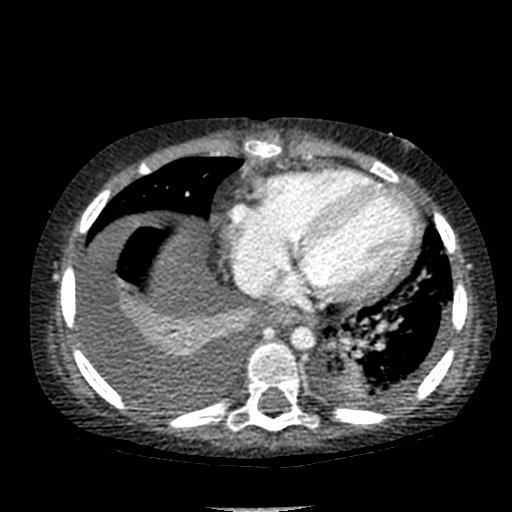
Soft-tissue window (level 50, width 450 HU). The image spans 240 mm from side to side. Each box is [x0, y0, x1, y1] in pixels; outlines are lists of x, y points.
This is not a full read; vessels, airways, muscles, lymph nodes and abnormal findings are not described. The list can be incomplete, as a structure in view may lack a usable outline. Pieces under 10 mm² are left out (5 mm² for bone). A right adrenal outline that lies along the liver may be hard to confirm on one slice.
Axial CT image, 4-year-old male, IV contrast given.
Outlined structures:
Right lung at outline 192,156 233,157 242,162 216,190 206,217 167,209 146,210 121,216 92,237 88,236 90,228 109,201 126,186 174,160; [117, 227, 167, 283]; area 16.0 cm². The heart is at outline 296,164 333,164 359,170 395,187 414,203 421,217 421,239 414,261 400,278 364,299 325,307 271,305 248,297 232,284 222,267 219,250 222,221 230,203 240,190 257,178; area 51.9 cm². Vertebral canal at [260, 390, 286, 412]. The esophagus is at [270, 310, 301, 324]. Left lung at outline 430,224 439,234 449,258 452,299 433,347 418,370 387,389 375,388 367,382 359,360 368,350 379,345 375,338 378,329 358,319 358,312 390,292 405,276 418,254 424,230; area 18.7 cm². Bone at [61, 269, 75, 325]; outline 76,352 80,352 83,355 96,372 117,394 122,404 122,407 117,407 113,405 101,396 90,385 78,367 74,356; outline 105,191 107,191 109,194 104,205 88,228 84,231 81,231 80,223 85,211 90,204 100,194; [142, 166, 147, 172]; outline 215,404 220,404 224,408 223,413 214,416 215,418 218,418 217,421 209,421 191,427 176,427 172,423 184,414 201,410; outline 266,344 284,346 292,356 296,368 297,392 295,401 292,403 279,387 269,385 258,398 257,409 265,416 274,419 289,413 296,407 302,413 316,416 317,426 311,428 302,423 292,423 280,429 267,429 248,423 234,430 228,424 230,414 244,407 251,397 249,385 252,381 248,366 254,352; [246, 141, 279, 157]; [337, 409, 383, 424]; [371, 162, 397, 181]; outline 450,350 452,352 452,357 445,374 438,384 427,395 424,397 420,397 418,390 422,382 438,362; [434, 214, 455, 251]; [452, 286, 467, 328]. The body surface (skin) is at outline 290,116 348,122 401,137 428,155 463,197 487,249 497,309 495,334 487,362 466,400 446,422 414,435 350,451 269,459 224,459 171,453 97,435 73,423 51,402 38,381 29,327 30,281 36,249 46,222 70,181 101,150 146,128 195,118.